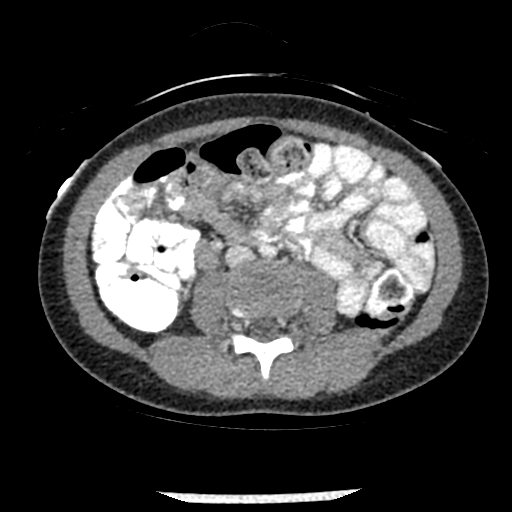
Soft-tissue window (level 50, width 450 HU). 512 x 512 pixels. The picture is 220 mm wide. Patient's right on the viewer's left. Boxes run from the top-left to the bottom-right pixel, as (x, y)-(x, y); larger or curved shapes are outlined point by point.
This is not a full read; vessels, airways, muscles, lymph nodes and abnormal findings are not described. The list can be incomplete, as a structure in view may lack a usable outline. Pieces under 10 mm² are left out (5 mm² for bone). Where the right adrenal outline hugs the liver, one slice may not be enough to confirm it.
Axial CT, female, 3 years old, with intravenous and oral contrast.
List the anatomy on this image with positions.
Small bowel at outline (312, 142) (358, 148) (385, 166) (388, 176) (398, 176) (415, 192) (428, 218) (427, 228) (435, 243) (435, 273) (426, 294) (418, 293) (398, 269) (388, 266) (376, 276) (350, 319) (335, 310) (338, 289) (335, 280) (293, 253) (266, 242) (254, 248) (242, 243) (229, 245) (222, 257) (224, 270) (201, 271) (191, 284) (176, 273) (152, 263) (124, 259) (99, 264) (93, 261) (90, 233) (98, 209) (126, 175) (155, 148) (181, 145) (186, 149) (187, 157) (177, 175) (177, 185) (185, 195) (199, 199) (214, 197) (231, 181) (263, 188) (284, 171) (306, 168) (313, 156). Large bowel: outline (113, 261) (154, 265) (185, 282) (187, 288) (183, 301) (168, 326) (157, 332) (142, 331) (126, 324) (106, 307) (96, 288) (93, 271) (97, 266); outline (252, 122) (276, 124) (302, 136) (311, 146) (309, 163) (303, 168) (284, 170) (261, 187) (231, 179) (213, 195) (195, 197) (186, 194) (178, 184) (178, 176) (190, 153) (202, 142); outline (388, 268) (398, 271) (410, 284) (415, 292) (415, 300) (408, 316) (399, 326) (388, 333) (379, 335) (357, 328) (353, 321) (374, 282). Bone: outline (235, 335) (242, 335) (261, 343) (271, 342) (280, 337) (287, 337) (290, 339) (293, 348) (289, 352) (282, 352) (278, 354) (272, 360) (268, 377) (264, 378) (261, 374) (260, 362) (252, 352) (245, 351) (237, 353) (235, 351) (233, 343) (233, 336). Body surface (skin): outline (239, 91) (305, 94) (358, 108) (427, 153) (459, 191) (483, 241) (488, 271) (487, 298) (481, 321) (470, 343) (437, 376) (393, 399) (341, 414) (200, 417) (163, 411) (118, 393) (85, 371) (63, 348) (46, 317) (38, 281) (42, 235) (52, 202) (62, 185) (84, 161) (142, 118) (191, 98).